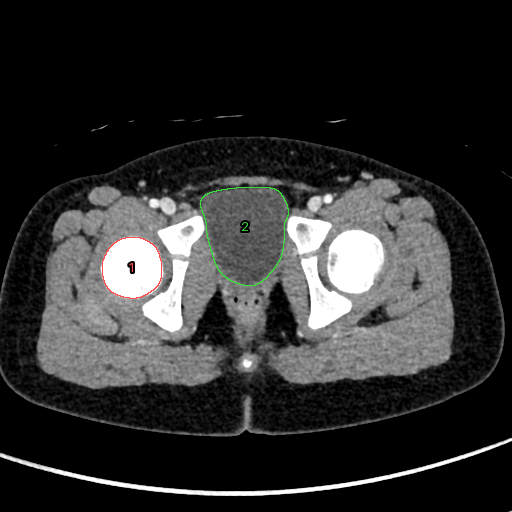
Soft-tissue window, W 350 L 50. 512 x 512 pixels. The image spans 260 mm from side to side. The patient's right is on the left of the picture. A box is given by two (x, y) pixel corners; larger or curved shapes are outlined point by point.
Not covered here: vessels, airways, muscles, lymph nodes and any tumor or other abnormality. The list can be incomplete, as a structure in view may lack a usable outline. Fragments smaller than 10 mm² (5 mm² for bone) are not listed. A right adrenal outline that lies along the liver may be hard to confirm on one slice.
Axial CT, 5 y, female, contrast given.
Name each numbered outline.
1: right femoral head
2: urinary bladder
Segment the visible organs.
Right femoral head at outline (125, 237) (140, 237) (149, 241) (156, 247) (161, 260) (161, 278) (158, 285) (141, 297) (129, 298) (117, 295) (107, 288) (103, 280) (102, 260) (106, 251) (114, 242). Urinary bladder: outline (236, 187) (274, 188) (281, 193) (288, 208) (281, 257) (268, 276) (255, 285) (233, 282) (218, 270) (200, 207) (200, 200) (205, 194). Rectum at (231, 292)-(261, 312). Left femoral head at outline (355, 229) (367, 231) (376, 236) (383, 249) (381, 269) (371, 287) (362, 292) (350, 292) (338, 288) (332, 283) (327, 272) (327, 255) (331, 243) (342, 232). Other bones at outline (176, 260) (182, 260) (186, 264) (186, 268) (181, 287) (181, 324) (177, 329) (172, 331) (163, 328) (149, 318) (145, 314) (143, 307) (153, 297) (164, 292) (169, 287) (174, 270) (173, 263); (159, 216)-(203, 255); (288, 216)-(329, 253); outline (307, 257) (313, 257) (316, 260) (317, 274) (322, 285) (330, 291) (334, 291) (337, 288) (342, 290) (344, 292) (343, 295) (350, 303) (350, 307) (345, 313) (321, 327) (312, 327) (309, 324) (312, 307) (310, 289) (302, 266) (303, 260). Outer skin contour at outline (217, 136) (277, 136) (350, 150) (424, 178) (456, 198) (483, 238) (503, 309) (503, 347) (487, 378) (473, 389) (432, 407) (368, 425) (309, 435) (241, 435) (216, 439) (144, 433) (87, 421) (31, 403) (3, 384) (0, 376) (1, 269) (32, 206) (49, 190) (68, 180) (111, 170) (167, 146).